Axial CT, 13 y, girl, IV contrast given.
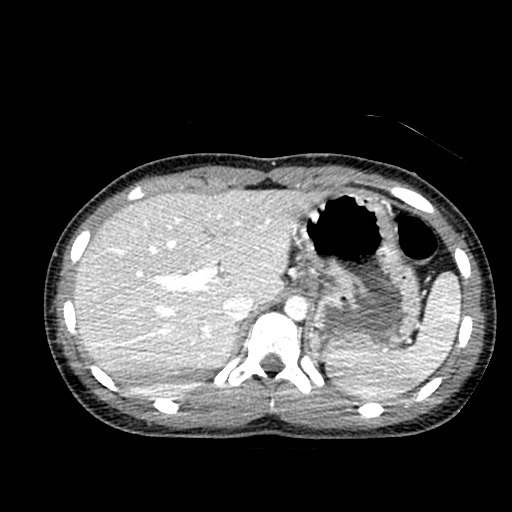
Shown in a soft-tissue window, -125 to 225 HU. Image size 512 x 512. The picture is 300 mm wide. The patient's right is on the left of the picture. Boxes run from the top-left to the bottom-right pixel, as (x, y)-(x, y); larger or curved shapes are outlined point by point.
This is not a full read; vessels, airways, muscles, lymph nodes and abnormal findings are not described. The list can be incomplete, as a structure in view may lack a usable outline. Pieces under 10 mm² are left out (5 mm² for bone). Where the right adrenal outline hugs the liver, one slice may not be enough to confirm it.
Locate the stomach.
Outline (334, 192) (366, 194) (386, 209) (397, 248) (417, 277) (419, 310) (410, 335) (395, 349) (375, 352) (336, 348) (330, 349) (321, 361) (317, 361) (309, 348) (309, 333) (317, 308) (314, 299) (320, 289) (338, 291) (341, 285) (334, 275) (301, 261) (292, 227) (300, 216).
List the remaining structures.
- Liver: outline (314, 190) (329, 190) (331, 193) (293, 222) (289, 233) (289, 258) (279, 275) (284, 281) (282, 289) (255, 309) (256, 299) (247, 293) (231, 295) (221, 302) (223, 315) (238, 324) (237, 336) (224, 366) (198, 388) (178, 399) (130, 397) (95, 362) (84, 345) (77, 324) (75, 281) (92, 240) (116, 212) (136, 202) (169, 193) (191, 193) (217, 199) (231, 191)
- Spinal canal: outline (271, 352) (280, 355) (285, 362) (284, 367) (276, 373) (267, 373) (262, 368) (259, 361) (263, 355)
- Pancreas: (318, 272)-(339, 290)
- Spleen: outline (446, 271) (457, 277) (461, 307) (457, 331) (444, 361) (412, 389) (389, 399) (361, 399) (336, 388) (326, 374) (326, 355) (332, 350) (393, 353) (411, 347) (420, 331) (432, 285) (437, 276)
- Large intestine: outline (401, 213) (412, 213) (419, 216) (433, 228) (437, 235) (439, 244) (437, 254) (424, 265) (420, 266) (411, 263) (404, 256) (399, 247) (394, 227) (394, 218)
- Bones: outline (68, 301) (72, 304) (74, 308) (76, 320) (74, 333) (72, 333) (67, 328) (63, 314) (64, 304); outline (84, 231) (87, 231) (89, 233) (88, 242) (80, 257) (77, 260) (73, 261) (71, 258) (71, 248) (76, 238); (91, 366)-(116, 390); (128, 187)-(143, 199); outline (157, 398) (170, 398) (171, 401) (177, 405) (175, 413) (165, 413) (160, 411) (154, 405); outline (273, 312) (288, 318) (298, 331) (297, 366) (309, 381) (311, 386) (309, 392) (302, 392) (288, 379) (276, 378) (285, 364) (281, 356) (274, 351) (266, 353) (258, 362) (265, 377) (253, 373) (238, 385) (231, 385) (227, 379) (223, 386) (216, 385) (215, 377) (228, 363) (239, 358) (235, 366) (238, 367) (245, 361) (248, 349) (244, 344) (249, 339) (254, 324) (261, 316); outline (305, 356) (309, 358) (318, 373) (322, 377) (322, 385) (317, 385) (302, 367) (301, 360); outline (371, 402) (379, 404) (383, 410) (378, 415) (368, 418) (363, 416) (358, 410) (364, 404); outline (396, 187) (404, 188) (419, 194) (430, 204) (433, 211) (427, 212) (418, 209) (396, 196) (392, 192) (392, 189); (416, 378)-(441, 400); outline (456, 249) (463, 251) (468, 258) (470, 265) (470, 274) (467, 277) (462, 274) (458, 267) (455, 259); outline (465, 316) (471, 318) (472, 329) (466, 344) (462, 347) (459, 345) (459, 330)
- Skin surface: outline (196, 152) (247, 154) (265, 159) (305, 152) (336, 152) (388, 162) (424, 178) (462, 212) (477, 234) (491, 269) (497, 327) (487, 365) (471, 394) (451, 419) (438, 427) (403, 436) (302, 438) (273, 433) (224, 438) (149, 436) (141, 435) (132, 428) (115, 428) (103, 423) (74, 398) (55, 365) (44, 330) (44, 279) (54, 246) (77, 211) (116, 177) (151, 160)